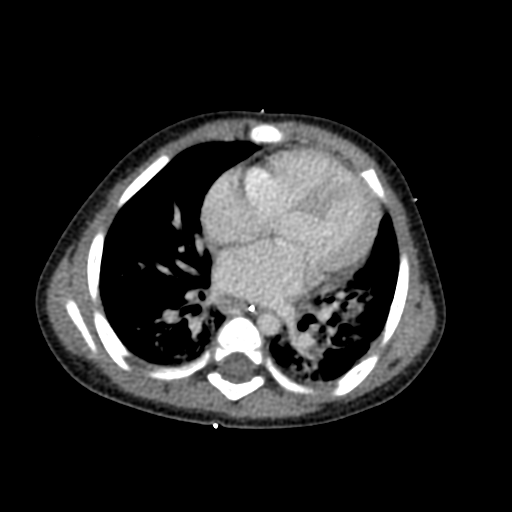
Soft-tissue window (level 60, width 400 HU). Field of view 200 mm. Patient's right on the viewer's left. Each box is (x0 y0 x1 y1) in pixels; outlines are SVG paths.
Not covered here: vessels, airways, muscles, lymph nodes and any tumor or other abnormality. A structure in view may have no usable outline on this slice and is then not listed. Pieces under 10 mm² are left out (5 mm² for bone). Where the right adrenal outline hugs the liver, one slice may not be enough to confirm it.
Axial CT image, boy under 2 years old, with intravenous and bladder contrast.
On this slice:
[{"structure": "right lung", "location": ["outline M211 142H249L255 150L225 169L203 195L199 230L193 232V244L199 258L206 253L209 256L207 281L188 287L180 305L165 307L154 320L163 325L154 335L155 346L160 344V338L180 323L188 330L187 340L167 361H154L129 348L108 319L100 289L104 243L116 216L133 196L180 153Z with a hole M175 203L182 213L180 233L171 225Z with a hole M175 257L205 275L197 278L181 271L173 263Z with a hole M154 261L171 266L174 275L166 276L159 272L153 266Z"]},
{"structure": "heart", "location": ["outline M291 144L317 146L341 156L371 189L379 202L381 214L367 253L346 279L323 293L288 307L274 308L214 288L211 279L213 259L202 230L201 209L211 187L229 169L258 152Z"]},
{"structure": "spinal canal", "location": ["(221 351 253 382)"]},
{"structure": "esophagus", "location": ["(224 297 259 318)"]},
{"structure": "left lung", "location": ["(270 337 291 364)", "outline M385 216L392 222L398 251L397 280L387 317L367 350L342 374L325 379L318 372L324 352L332 344L340 326L353 319L363 306L359 298L361 292L353 295L346 283L369 255L380 222Z"]},
{"structure": "skeleton", "location": ["outline M69 301H72L76 305L83 323L95 346V349H92L88 345L81 331L68 313L66 305Z", "(87 234 103 298)", "outline M97 312L105 319L127 352L125 355L122 356V359L127 366L126 369L121 367L114 361L104 347L95 326L94 319L95 314Z", "outline M162 156H165L168 159L165 164L132 195L125 201L120 203V198L133 181Z", "outline M206 353L209 355L205 363L200 368L186 376L166 379L155 377L152 375L156 372H160L163 370L188 368L200 361Z", "outline M212 373H217L222 379L233 384L249 382L257 376L260 377L263 380V382L261 385L249 393L237 399H230L208 379V375Z", "(215 317 261 363)", "(251 125 281 141)", "outline M268 361L286 379L304 388L307 391H294L283 386L272 374L267 364Z", "outline M373 356H375L377 359L374 366L367 375L348 392L341 395L336 394L335 391L339 385V381L358 364Z", "(361 169 383 197)", "outline M403 258H405L407 261L408 266V288L405 303L400 319L395 329L390 337L384 342L383 340L384 333L386 331V323L394 298L396 285L398 282V275L400 272V264Z"]},
{"structure": "outer skin contour", "location": ["outline M220 111L293 113L335 121L373 141L400 170L414 198L436 264L444 298V325L425 366L403 390L385 402L337 420L309 426L232 428L198 424L161 417L96 394L72 377L51 351L37 315V288L45 264L73 216L103 178L142 141L177 122Z"]}]